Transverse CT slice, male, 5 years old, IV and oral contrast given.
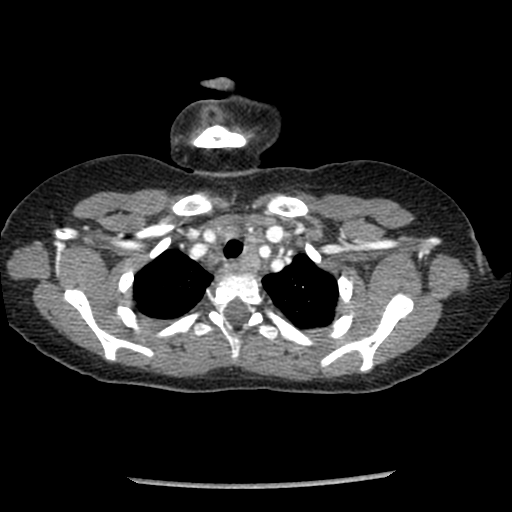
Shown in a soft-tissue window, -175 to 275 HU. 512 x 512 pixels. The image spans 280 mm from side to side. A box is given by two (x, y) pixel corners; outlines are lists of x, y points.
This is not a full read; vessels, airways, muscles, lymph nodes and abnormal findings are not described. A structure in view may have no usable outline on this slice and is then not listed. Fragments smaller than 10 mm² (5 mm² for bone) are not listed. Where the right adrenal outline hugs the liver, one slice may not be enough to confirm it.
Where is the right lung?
Outline (167, 250) (179, 251) (210, 274) (211, 279) (200, 299) (188, 310) (174, 317) (154, 317) (140, 309) (134, 295) (134, 278) (144, 267).
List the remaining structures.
- Spinal canal: outline (235, 300) (239, 300) (245, 303) (249, 311) (247, 321) (240, 326) (231, 325) (225, 318) (226, 306) (230, 302)
- Left lung: outline (300, 254) (306, 256) (317, 268) (335, 281) (337, 297) (332, 309) (331, 320) (325, 325) (306, 327) (297, 325) (274, 302) (262, 282) (265, 276) (277, 274) (289, 266)
- Esophagus: (241, 254)-(260, 267)
- Bones: outline (68, 289) (79, 290) (83, 293) (88, 301) (92, 317) (96, 325) (101, 330) (119, 340) (123, 340) (148, 348) (152, 352) (152, 355) (147, 356) (131, 348) (119, 346) (114, 352) (114, 359) (107, 358) (105, 356) (104, 348) (93, 330) (81, 316) (79, 311) (64, 298) (64, 294); (117, 306)-(137, 329); (118, 269)-(133, 292); (149, 238)-(170, 257); outline (190, 315) (194, 315) (196, 317) (186, 331) (177, 331) (172, 334) (164, 336) (161, 334) (163, 330) (174, 322); outline (193, 195) (200, 195) (204, 197) (210, 203) (211, 207) (207, 211) (198, 214) (177, 214) (174, 211) (173, 206) (182, 198); outline (216, 126) (222, 128) (231, 134) (237, 134) (243, 139) (244, 142) (239, 146) (227, 145) (222, 147) (203, 147) (195, 143) (197, 139) (206, 130); (195, 324)-(210, 335); outline (245, 275) (248, 277) (251, 276) (256, 281) (260, 301) (258, 303) (249, 303) (242, 300) (239, 296) (236, 295) (232, 299) (224, 303) (226, 305) (221, 312) (224, 318) (222, 326) (226, 334) (233, 340) (237, 341) (234, 341) (232, 345) (224, 331) (213, 322) (209, 314) (210, 312) (216, 312) (218, 314) (220, 313) (216, 306) (218, 303) (216, 300) (216, 289) (219, 284) (224, 279) (231, 276); (233, 349)-(237, 356); (248, 312)-(262, 325); (260, 326)-(276, 338); outline (281, 196) (296, 198) (300, 200) (306, 206) (306, 212) (303, 215) (296, 216) (288, 214) (277, 214) (271, 212) (268, 208) (268, 205) (273, 200); outline (269, 312) (278, 316) (303, 334) (309, 340) (309, 343) (299, 344) (291, 339) (284, 337) (277, 325) (269, 316); (305, 244)-(321, 262); outline (399, 294) (409, 298) (413, 303) (413, 307) (410, 312) (396, 322) (392, 330) (376, 348) (372, 358) (372, 365) (368, 369) (362, 370) (360, 368) (363, 363) (363, 357) (361, 352) (357, 349) (350, 350) (342, 354) (327, 365) (322, 365) (321, 361) (338, 348) (349, 343) (361, 341) (373, 335) (382, 319) (385, 308) (390, 301); (331, 314)-(351, 338); (338, 277)-(352, 302)
- Skin surface: outline (218, 80) (228, 80) (248, 95) (272, 102) (279, 109) (281, 127) (267, 155) (273, 164) (312, 167) (333, 162) (373, 160) (408, 170) (446, 193) (466, 216) (488, 261) (498, 271) (510, 276) (510, 295) (487, 325) (453, 356) (419, 375) (382, 390) (343, 394) (256, 389) (189, 393) (110, 383) (58, 363) (22, 337) (12, 325) (1, 298) (1, 225) (7, 217) (39, 184) (74, 165) (115, 154) (163, 156) (168, 150) (171, 129) (178, 115) (203, 97)